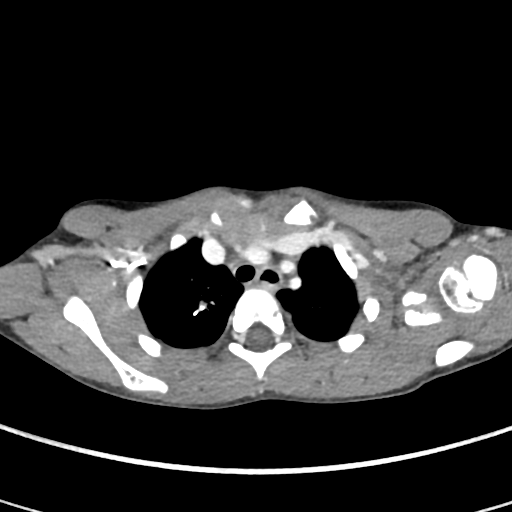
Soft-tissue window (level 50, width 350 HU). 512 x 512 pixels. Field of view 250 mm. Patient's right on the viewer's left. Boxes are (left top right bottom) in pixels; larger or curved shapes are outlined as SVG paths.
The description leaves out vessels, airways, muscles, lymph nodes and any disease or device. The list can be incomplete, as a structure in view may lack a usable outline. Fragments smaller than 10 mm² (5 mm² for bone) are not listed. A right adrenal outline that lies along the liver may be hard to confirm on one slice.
Axial CT image, male aged 5, with contrast.
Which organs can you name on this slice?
Right lung, thymus, spinal canal, esophagus and left lung.
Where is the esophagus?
Outline M267 265L275 267L280 272L283 281L279 286L271 288L262 283L256 282L259 270L263 266Z.
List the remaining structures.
- Right lung: outline M192 240L199 241L202 259L210 266L224 267L241 285L242 291L214 340L205 345L178 347L151 331L140 299L146 280L158 263Z with a hole M201 293L216 304L210 307L209 312L192 316Z
- Thymus: outline M254 213H264L272 217L277 223V229L274 232L256 235L236 243H230L223 239V230L229 223L238 218Z
- Spinal canal: outline M256 321L266 325L273 334L275 339V345L272 348L265 351H254L246 347L244 343L246 334L251 324Z
- Left lung: outline M320 248L332 253L355 293V312L345 332L334 339H317L303 333L296 326L292 313L278 296L282 290L297 292L302 287V257L309 250Z
- Bones: outline M73 297L79 298L88 307L100 335L108 348L118 358L134 369L163 382L167 386V389L164 392L151 389H131L124 384L118 371L108 357L80 327L65 318L63 309Z; (126 277 142 307); (139 335 160 356); (171 234 185 248); (212 213 221 224); outline M283 342H288L291 345L290 348L270 362L266 366L260 378L258 377L255 369L249 362L236 355L229 349V345L231 343H236L239 344L245 350L256 353H262L273 349L277 344Z; outline M251 289L265 290L274 300L280 311L283 322V331L280 334H277L258 319L255 320L243 332H238L234 329L232 318L235 315L237 304L244 293Z; outline M301 201L306 202L315 214H311L309 216L310 222L307 224L287 223L284 220L285 216L294 206Z; (334 243 357 278); (339 334 363 352); (363 298 379 321); (402 292 425 305); outline M408 310H413L420 313H436L439 315L440 319L436 322L426 325H410L405 320V313Z; outline M452 341L467 342L472 347L460 358L444 365H438L436 362V353L438 349L444 344Z; outline M472 255L486 258L495 266V289L491 298L485 300L478 299L469 290L466 293L467 297L476 302H481V307L472 312L457 311L446 302L441 292L440 278L449 267L465 276L463 266L465 261Z
- Skin surface: outline M211 186H307L357 199L413 200L434 206L465 222L510 228V350L393 397L333 405L261 400L225 409H199L134 401L99 391L1 338V262L16 256L38 240L72 207L96 198L166 199Z